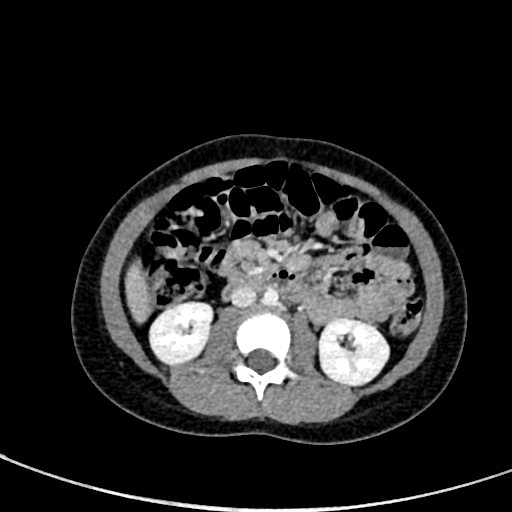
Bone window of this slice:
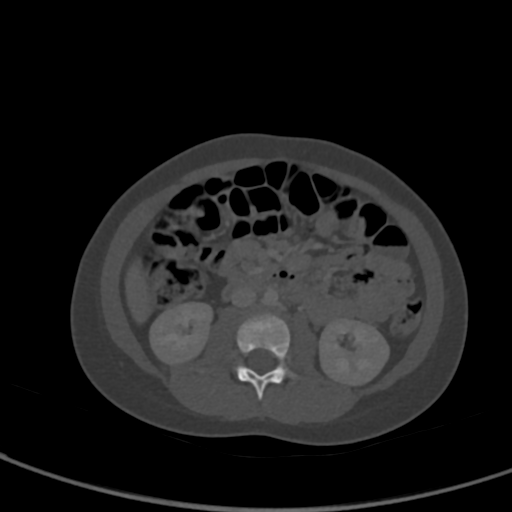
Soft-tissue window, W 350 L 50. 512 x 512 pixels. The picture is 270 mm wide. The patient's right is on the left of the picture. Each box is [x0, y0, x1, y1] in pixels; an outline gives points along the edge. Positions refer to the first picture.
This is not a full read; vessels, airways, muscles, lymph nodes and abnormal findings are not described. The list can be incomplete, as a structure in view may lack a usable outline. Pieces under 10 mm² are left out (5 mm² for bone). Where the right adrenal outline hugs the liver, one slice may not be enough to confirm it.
Pediatric CT, axial slice, female aged 4, with contrast.
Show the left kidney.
Outline 337,318 350,318 368,324 381,334 389,347 389,356 380,371 362,385 354,386 338,382 322,369 319,339 324,328; 10.5 cm².
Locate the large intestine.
Outline 147,252 175,258 182,264 205,267 211,275 205,293 202,296 180,301 151,313 150,286 143,264 143,257; [390, 298, 423, 337]; 9.9 cm².
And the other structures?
- Spinal canal: [247, 350, 274, 373]
- Liver: [125, 257, 149, 324]; 3.4 cm²
- Duodenum: outline 279,268 285,268 290,270 297,276 297,281 289,293 282,295 274,287 271,286 267,286 262,291 258,291 252,287 239,287 231,293 227,301 224,301 222,299 221,293 226,285 230,282 252,282; 3.0 cm²
- Small intestine: outline 274,160 290,161 355,188 379,204 404,231 409,240 409,264 415,286 411,296 386,320 375,323 339,316 322,326 310,320 306,307 294,297 299,276 284,266 286,259 302,253 325,255 338,252 358,244 359,240 337,230 323,237 316,229 313,217 304,217 285,202 283,209 293,225 293,232 266,239 259,257 239,263 223,277 201,263 163,255 154,248 149,238 152,221 179,190 204,178 with a hole 226,212 232,217 230,242 225,246 202,243 198,237 219,229 with a hole 326,264 344,265 354,271 345,278 345,283 348,287 360,289 355,299 332,297 327,293 325,283 312,286 305,281 309,267; 63.8 cm²
- Right kidney: outline 185,302 202,302 211,307 213,316 209,333 203,349 195,358 184,363 169,365 161,361 153,352 149,342 149,331 160,314; 8.7 cm²
- Bones: outline 264,314 276,316 287,326 289,345 283,363 293,375 287,373 280,383 268,382 263,389 261,399 259,399 254,386 249,381 241,381 238,378 236,368 242,365 253,370 258,375 263,375 273,370 280,363 280,360 271,351 263,347 256,347 244,353 238,346 237,336 238,330 244,322 254,316
- Skin surface: outline 235,134 310,138 357,152 398,177 438,219 461,267 467,298 467,323 462,352 451,379 440,395 414,418 380,435 329,445 299,443 264,435 192,435 164,429 131,415 104,396 87,376 72,338 71,303 82,256 96,229 114,203 150,171 198,144